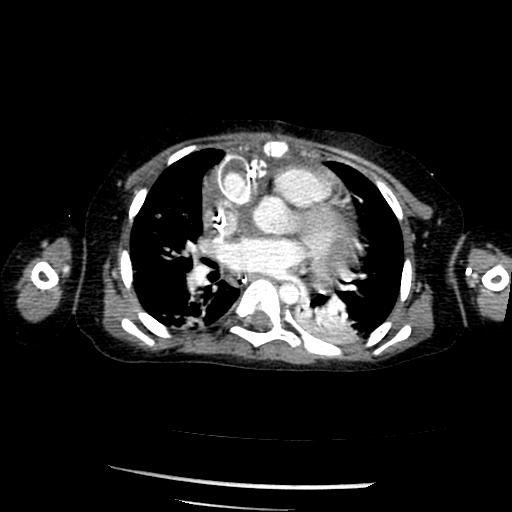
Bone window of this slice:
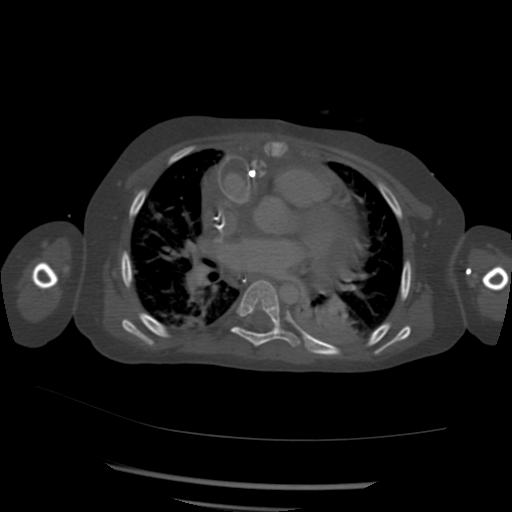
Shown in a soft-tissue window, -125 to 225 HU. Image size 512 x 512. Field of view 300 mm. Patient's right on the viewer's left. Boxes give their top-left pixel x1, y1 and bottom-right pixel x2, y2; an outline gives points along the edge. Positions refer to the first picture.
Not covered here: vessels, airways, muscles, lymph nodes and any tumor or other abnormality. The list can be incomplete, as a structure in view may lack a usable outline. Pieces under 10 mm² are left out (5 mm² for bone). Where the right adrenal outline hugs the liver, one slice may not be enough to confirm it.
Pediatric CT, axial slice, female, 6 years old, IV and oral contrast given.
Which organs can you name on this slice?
Right lung, heart, esophagus, vertebral canal and left lung.
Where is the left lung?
Outline [331, 162, 356, 169, 374, 184, 393, 212, 402, 234, 403, 266, 397, 298, 387, 317, 368, 332, 360, 331, 354, 325, 341, 298, 344, 292, 356, 288, 364, 244, 353, 196, 330, 168]; area 22.0 cm².
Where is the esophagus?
At x1=234 y1=272 x2=251 y2=287.
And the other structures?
- Right lung: outline [204, 148, 220, 150, 222, 157, 203, 179, 202, 229, 187, 244, 192, 265, 186, 276, 186, 285, 191, 297, 198, 301, 220, 280, 236, 288, 239, 294, 228, 310, 212, 323, 189, 316, 181, 323, 165, 324, 142, 306, 136, 294, 129, 248, 130, 232, 152, 184, 162, 171]; area 36.9 cm²
- Heart: outline [285, 159, 317, 164, 338, 182, 351, 202, 357, 232, 355, 250, 342, 268, 327, 277, 294, 281, 250, 268, 231, 269, 218, 257, 208, 240, 209, 215, 215, 210, 245, 202, 268, 171]; area 45.2 cm²
- Vertebral canal: x1=251 y1=310 x2=270 y2=328
- Bone: x1=31 y1=261 x2=58 y2=289; x1=120 y1=251 x2=132 y2=287; outline [123, 319, 129, 320, 139, 331, 152, 340, 153, 343, 150, 345, 136, 335, 124, 329, 122, 326]; x1=129 y1=190 x2=145 y2=217; outline [141, 312, 146, 313, 161, 324, 164, 327, 168, 336, 162, 337, 151, 331, 140, 319, 139, 314]; x1=168 y1=146 x2=194 y2=163; outline [260, 279, 268, 281, 275, 288, 278, 295, 280, 327, 286, 332, 292, 333, 299, 340, 300, 342, 298, 344, 293, 346, 284, 339, 271, 339, 262, 344, 254, 345, 230, 330, 234, 326, 237, 326, 251, 332, 266, 333, 273, 328, 274, 325, 270, 317, 260, 308, 255, 309, 244, 316, 241, 316, 237, 312, 246, 290, 253, 282]; x1=264 y1=142 x2=287 y2=156; outline [286, 314, 288, 314, 313, 339, 323, 344, 326, 344, 330, 347, 333, 347, 336, 350, 338, 350, 339, 353, 335, 355, 324, 355, 309, 351, 304, 345, 302, 334, 292, 323, 285, 318]; x1=367 y1=323 x2=390 y2=345; outline [406, 325, 410, 327, 410, 333, 406, 338, 390, 344, 378, 353, 374, 353, 377, 349, 390, 341]; outline [378, 182, 382, 183, 397, 200, 402, 213, 402, 216, 400, 218, 397, 216, 382, 194, 378, 186]; x1=401 y1=261 x2=411 y2=300; x1=482 y1=265 x2=508 y2=290
- Body surface (skin): outline [188, 116, 261, 118, 310, 128, 343, 130, 414, 156, 457, 203, 469, 223, 510, 234, 510, 302, 497, 334, 491, 339, 465, 335, 436, 353, 370, 371, 262, 371, 206, 362, 127, 363, 105, 355, 74, 327, 67, 327, 39, 345, 23, 343, 14, 334, 1, 300, 1, 263, 33, 230, 54, 222, 73, 225, 80, 221, 106, 175, 139, 136, 163, 122]